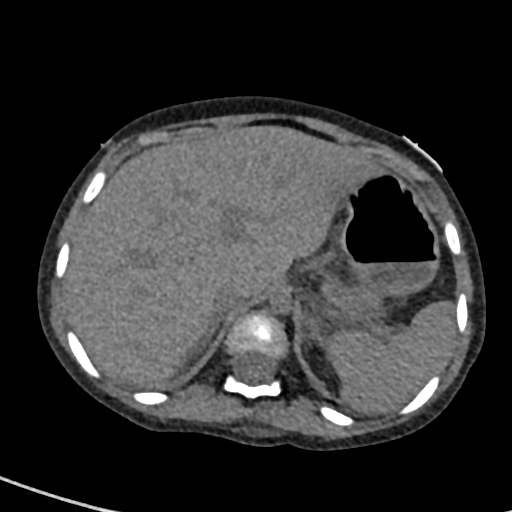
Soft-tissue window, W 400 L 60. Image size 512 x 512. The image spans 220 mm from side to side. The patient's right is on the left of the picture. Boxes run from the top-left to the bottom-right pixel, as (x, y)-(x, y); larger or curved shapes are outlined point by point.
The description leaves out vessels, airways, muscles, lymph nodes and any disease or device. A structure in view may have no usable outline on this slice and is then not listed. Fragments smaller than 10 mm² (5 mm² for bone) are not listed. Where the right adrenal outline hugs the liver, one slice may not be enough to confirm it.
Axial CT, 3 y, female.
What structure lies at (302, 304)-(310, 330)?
Left adrenal gland.
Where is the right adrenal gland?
Outline (216, 322) (218, 322) (218, 326) (207, 346) (198, 354) (191, 356) (192, 352) (198, 343).
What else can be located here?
- Spinal canal: outline (246, 351) (259, 352) (271, 357) (276, 363) (275, 376) (269, 381) (256, 385) (247, 384) (237, 379) (234, 375) (234, 361) (239, 354)
- Liver: outline (258, 127) (293, 130) (340, 146) (377, 162) (381, 170) (357, 182) (343, 196) (318, 248) (295, 257) (278, 279) (216, 315) (169, 379) (152, 385) (131, 385) (112, 379) (86, 349) (73, 327) (67, 304) (66, 285) (71, 257) (91, 206) (112, 177) (139, 154) (162, 146)
- Spleen: outline (444, 300) (453, 303) (456, 322) (456, 348) (448, 368) (432, 375) (394, 413) (365, 414) (343, 403) (340, 381) (324, 351) (327, 334) (360, 328) (385, 341) (404, 328) (419, 308)
- Stomach: outline (383, 173) (397, 176) (414, 192) (431, 218) (439, 241) (439, 262) (431, 282) (421, 291) (401, 297) (376, 295) (355, 287) (350, 264) (341, 246) (349, 214) (346, 199) (365, 180)
- Pancreas: outline (330, 279) (337, 280) (351, 288) (383, 300) (385, 302) (385, 307) (383, 310) (370, 317) (351, 317) (345, 315) (329, 303) (322, 294) (323, 284)
- Bones: (57, 244)-(68, 275); outline (70, 333) (73, 334) (80, 343) (90, 363) (97, 373) (96, 376) (88, 372) (78, 361) (73, 353) (68, 339) (68, 335); (84, 173)-(104, 201); (135, 392)-(165, 404); outline (229, 377) (231, 377) (236, 382) (251, 387) (259, 385) (270, 386) (274, 382) (276, 382) (278, 384) (279, 392) (276, 395) (262, 394) (257, 395) (255, 397) (248, 397) (238, 391) (229, 391) (225, 388) (225, 384); (252, 317)-(270, 340); (322, 407)-(351, 425); outline (433, 378) (437, 378) (437, 385) (432, 394) (420, 406) (410, 411) (403, 412) (403, 410); (446, 224)-(459, 253); (457, 295)-(467, 330)
- Skin surface: outline (226, 96) (274, 96) (344, 112) (412, 141) (436, 162) (447, 179) (465, 212) (477, 245) (485, 290) (485, 330) (477, 357) (458, 391) (448, 405) (421, 428) (390, 441) (331, 451) (253, 446) (208, 435) (155, 431) (126, 419) (92, 397) (69, 375) (54, 354) (38, 312) (38, 269) (52, 220) (74, 179) (114, 133) (136, 118) (175, 104)